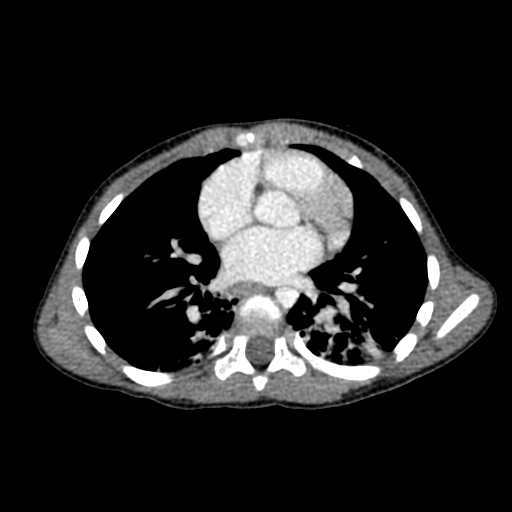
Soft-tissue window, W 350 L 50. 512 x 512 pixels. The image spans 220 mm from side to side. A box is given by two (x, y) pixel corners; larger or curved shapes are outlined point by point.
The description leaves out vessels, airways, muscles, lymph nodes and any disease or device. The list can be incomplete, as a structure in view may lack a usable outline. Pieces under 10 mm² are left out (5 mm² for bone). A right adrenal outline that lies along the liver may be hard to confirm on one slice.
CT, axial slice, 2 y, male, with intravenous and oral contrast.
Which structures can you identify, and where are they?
Right lung: outline (225, 149) (236, 154) (216, 166) (201, 181) (196, 204) (197, 218) (215, 249) (219, 263) (206, 283) (191, 274) (187, 283) (193, 289) (182, 298) (185, 316) (193, 327) (189, 338) (193, 342) (204, 341) (207, 346) (187, 355) (174, 367) (138, 367) (107, 343) (92, 320) (83, 282) (90, 245) (121, 203) (149, 178) (181, 160) (202, 158) with a hole (172, 237) (186, 251) (200, 254) (202, 261) (196, 266) (180, 258) (170, 258) (169, 241) with a hole (181, 284) (186, 287) (177, 296) (154, 301) (165, 290); (195, 295)-(231, 335); about 36.5 cm² on this slice. The heart is at outline (268, 149) (296, 150) (318, 159) (344, 183) (352, 208) (350, 229) (340, 248) (303, 273) (279, 283) (250, 281) (232, 272) (216, 249) (199, 213) (202, 191) (217, 170) (238, 156); about 29.3 cm² on this slice. Esophagus at (230, 282)-(271, 295). Spinal canal: (246, 338)-(273, 364). Left lung at (288, 296)-(311, 327); outline (310, 147) (321, 148) (369, 175) (402, 210) (423, 249) (427, 274) (423, 298) (411, 324) (400, 337) (394, 337) (396, 342) (389, 349) (374, 338) (364, 315) (358, 321) (352, 315) (351, 296) (371, 310) (375, 305) (360, 291) (358, 277) (364, 268) (361, 265) (344, 271) (342, 273) (346, 277) (334, 283) (330, 290) (320, 287) (311, 275) (313, 270) (333, 260) (347, 246) (354, 228) (355, 208) (354, 194) (348, 183) (309, 150); (312, 335)-(326, 348); (335, 335)-(345, 348); about 21.0 cm² on this slice. Skeleton at (72, 287)-(87, 314); (75, 238)-(88, 267); (85, 326)-(104, 353); (99, 194)-(122, 223); outline (126, 366) (136, 368) (139, 370) (165, 374) (168, 377) (169, 381) (155, 386) (148, 386) (138, 383) (124, 371) (124, 368); (214, 337)-(225, 353); outline (237, 336) (244, 336) (246, 339) (244, 355) (252, 367) (253, 371) (251, 373) (245, 373) (237, 370) (232, 372) (224, 379) (221, 379) (216, 375) (216, 362) (230, 353) (234, 345) (234, 339); (237, 132)-(253, 146); (242, 296)-(279, 318); (254, 376)-(266, 389); outline (279, 338) (284, 339) (288, 352) (293, 357) (300, 359) (303, 362) (305, 370) (301, 375) (295, 375) (290, 370) (285, 368) (280, 368) (274, 371) (270, 371) (268, 369) (269, 365) (275, 356) (275, 341); outline (296, 333) (302, 339) (305, 347) (314, 356) (321, 358) (324, 361) (339, 366) (372, 366) (376, 367) (378, 371) (375, 375) (363, 380) (345, 379) (342, 377) (331, 375) (315, 367) (295, 347) (294, 340); (350, 158)-(360, 167); (395, 334)-(416, 360); (400, 198)-(421, 230); (417, 302)-(433, 325); (428, 256)-(439, 288); outline (474, 294) (478, 298) (475, 306) (453, 327) (439, 337) (438, 332) (448, 318) (465, 300). Outer skin contour: outline (278, 118) (314, 121) (348, 131) (381, 149) (407, 172) (450, 244) (493, 289) (494, 315) (479, 339) (448, 363) (407, 384) (359, 401) (321, 409) (182, 409) (86, 385) (51, 365) (36, 344) (34, 317) (56, 262) (95, 190) (131, 159) (182, 132) (211, 124).